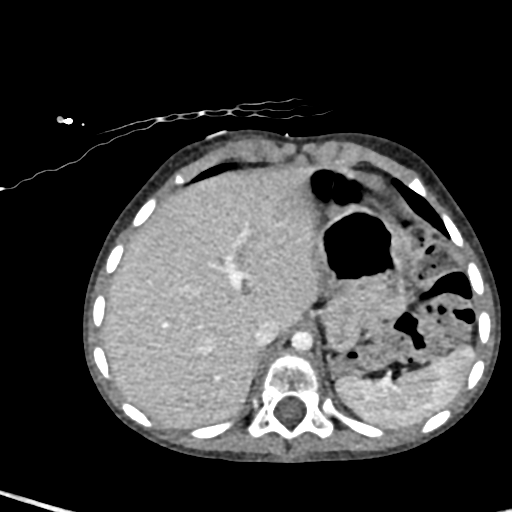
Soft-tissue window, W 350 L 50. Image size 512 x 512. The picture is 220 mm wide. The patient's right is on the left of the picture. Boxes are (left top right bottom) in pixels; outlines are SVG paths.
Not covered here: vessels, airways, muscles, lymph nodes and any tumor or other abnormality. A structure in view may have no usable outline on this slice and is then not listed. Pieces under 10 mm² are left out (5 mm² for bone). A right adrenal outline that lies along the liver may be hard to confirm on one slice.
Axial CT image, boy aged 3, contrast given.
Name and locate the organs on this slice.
Spinal canal: (275 399 304 424)
Right lung: (203 167 225 176)
Heart: (366 172 384 189)
Liver: outline M274 166L311 167L306 178V192L317 217L314 258L321 291L291 323L283 326L267 321L257 328L254 339L260 347L259 361L247 400L238 415L185 427L155 425L142 408L127 401L118 391L101 339L107 287L122 260L128 239L173 193L229 172Z
Spleen: outline M464 346L473 349V360L457 395L439 412L408 427L390 429L372 425L349 408L336 392L335 383L345 376L391 382L425 368Z
Stomach: outline M356 207L379 214L393 227L401 249L403 272L392 285L341 292L325 280L319 269L318 236L330 219Z
Small intestine: outline M393 286L404 289L406 305L389 321L387 331L402 338L421 362L404 364L392 361L366 373L333 375L331 361L338 354L328 346L322 329L320 314L324 305L333 296Z
Large intestine: (308 168 367 208); outline M401 217L420 223L454 256L463 268L473 294L475 325L472 338L433 356L418 355L405 337L390 331L392 321L416 301L400 229Z
Skeleton: (93 296 104 325); (94 348 107 377); (106 245 122 272); (123 404 150 426); (134 200 155 225); (192 423 229 438); outline M285 356L302 359L315 372L317 408L332 426L329 435L322 437L312 431H303L289 438L276 431H267L258 436L251 434L249 428L265 404L262 394L265 390L268 368L273 362Z with a hole M289 393L299 396L307 408L304 419L292 432H289L272 413L277 401Z; outline M328 399L330 400L333 408L342 416L374 427L378 429L381 432V434L378 436H368L360 433L353 429L334 413L325 411L323 405L325 401Z; (409 179 425 195); (423 411 449 431); (443 215 462 245); (468 263 483 293); (468 361 483 387); (479 313 490 342)
Outer skin contour: outline M240 126L264 127L294 134L355 132L386 138L421 158L463 213L482 247L495 283L500 307V340L492 373L481 395L462 418L438 436L411 449L369 459L314 463L228 461L187 455L158 445L126 425L103 399L86 362L82 322L88 282L106 236L129 201L170 156L208 134Z